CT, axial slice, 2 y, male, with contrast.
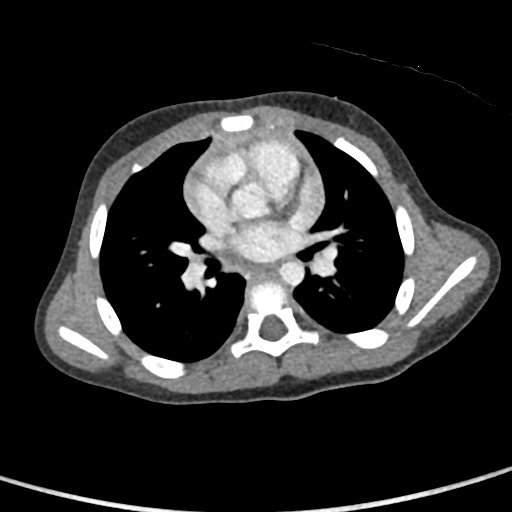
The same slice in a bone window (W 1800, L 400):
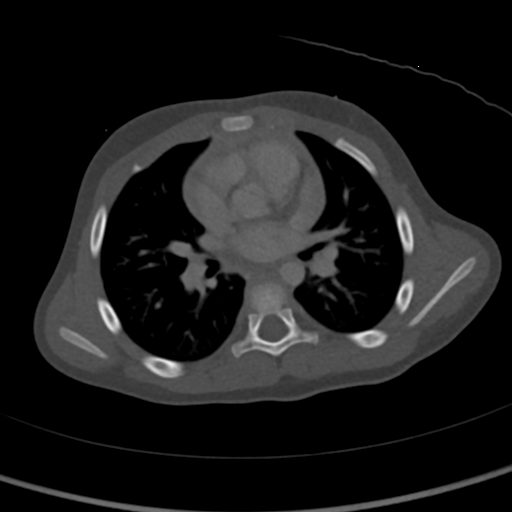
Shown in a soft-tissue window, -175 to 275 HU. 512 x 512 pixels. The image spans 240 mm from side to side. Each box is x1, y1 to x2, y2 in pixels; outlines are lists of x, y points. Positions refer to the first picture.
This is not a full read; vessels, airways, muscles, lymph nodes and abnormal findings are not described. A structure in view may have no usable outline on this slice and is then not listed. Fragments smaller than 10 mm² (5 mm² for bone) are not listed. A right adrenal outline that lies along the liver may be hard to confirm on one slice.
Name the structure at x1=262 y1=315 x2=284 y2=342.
Spinal canal.
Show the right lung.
Outline [201, 140, 206, 140, 207, 146, 190, 165, 181, 185, 185, 205, 204, 229, 197, 239, 201, 251, 178, 240, 171, 241, 167, 248, 187, 260, 180, 279, 189, 292, 195, 290, 203, 297, 207, 289, 216, 286, 216, 278, 206, 276, 208, 259, 217, 261, 221, 272, 238, 274, 245, 285, 235, 323, 219, 347, 200, 359, 177, 361, 146, 351, 124, 331, 104, 290, 100, 252, 108, 214, 126, 182, 173, 146].
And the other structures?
- Thymus: outline [264, 129, 282, 130, 295, 137, 314, 162, 321, 180, 318, 179, 301, 153, 287, 141, 278, 138, 261, 138, 243, 143, 214, 157, 199, 175, 195, 185, 194, 200, 201, 219, 200, 221, 189, 209, 183, 194, 183, 186, 189, 170, 210, 147, 213, 139, 229, 133]
- Heart: outline [262, 140, 284, 142, 295, 149, 315, 176, 322, 200, 313, 223, 296, 243, 275, 255, 250, 257, 231, 250, 209, 231, 198, 210, 196, 189, 203, 172, 216, 158]
- Esophagus: x1=243 y1=264 x2=273 y2=274
- Left lung: outline [301, 132, 321, 138, 352, 158, 372, 178, 391, 209, 403, 257, 401, 279, 389, 310, 367, 329, 331, 329, 315, 319, 294, 296, 294, 291, 303, 282, 314, 279, 320, 294, 336, 299, 326, 287, 329, 281, 350, 301, 353, 300, 351, 293, 336, 278, 339, 271, 336, 259, 340, 249, 347, 247, 341, 237, 350, 228, 344, 220, 335, 227, 314, 228, 326, 207, 326, 188, 318, 164, 298, 135]
- Skeleton: outline [61, 327, 65, 327, 76, 332, 89, 340, 98, 347, 107, 357, 102, 358, 66, 340, 60, 335, 59, 329]; x1=89 y1=205 x2=106 y2=257; outline [98, 298, 104, 299, 110, 305, 115, 313, 120, 325, 120, 329, 116, 334, 113, 334, 104, 324, 97, 308, 96, 300]; x1=142 y1=356 x2=183 y2=378; x1=222 y1=115 x2=252 y2=131; outline [266, 283, 281, 287, 285, 295, 281, 307, 283, 309, 290, 308, 298, 328, 302, 332, 316, 333, 318, 340, 316, 343, 301, 341, 295, 343, 278, 355, 251, 349, 236, 357, 231, 348, 234, 344, 246, 338, 248, 334, 248, 315, 258, 312, 252, 306, 251, 292, 253, 288] with a hole [269, 313, 276, 314, 288, 328, 288, 332, 281, 339, 273, 342, 262, 339, 257, 331, 263, 317]; outline [338, 138, 342, 138, 363, 152, 374, 165, 377, 172, 376, 174, 374, 175, 371, 173, 358, 160, 336, 146, 335, 142]; x1=348 y1=329 x2=387 y2=348; x1=396 y1=207 x2=414 y2=254; x1=396 y1=278 x2=414 y2=313; outline [471, 257, 475, 258, 475, 263, 471, 270, 454, 284, 417, 323, 411, 326, 408, 325, 410, 321, 442, 287, 452, 273, 464, 261]
- Outer skin contour: outline [286, 90, 331, 96, 366, 112, 399, 145, 430, 196, 449, 213, 482, 230, 491, 239, 499, 256, 499, 273, 491, 294, 475, 316, 442, 347, 393, 377, 285, 401, 160, 403, 81, 381, 55, 367, 38, 345, 34, 329, 36, 312, 64, 248, 82, 181, 102, 145, 131, 120, 159, 108]